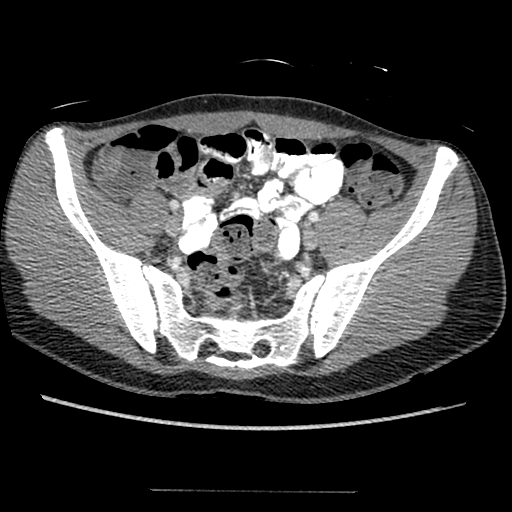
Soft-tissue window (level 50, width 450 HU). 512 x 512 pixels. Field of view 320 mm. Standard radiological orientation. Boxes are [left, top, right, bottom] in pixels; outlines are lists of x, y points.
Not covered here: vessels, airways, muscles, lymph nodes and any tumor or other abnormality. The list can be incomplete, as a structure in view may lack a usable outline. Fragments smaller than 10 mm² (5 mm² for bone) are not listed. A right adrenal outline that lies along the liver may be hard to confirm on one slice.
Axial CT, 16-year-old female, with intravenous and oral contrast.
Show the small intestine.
Outline 242,128 308,142 329,139 337,147 337,158 343,168 341,187 334,196 299,219 298,248 287,258 283,259 278,250 279,229 275,218 270,215 254,217 244,212 219,221 205,246 187,252 179,246 182,205 196,188 197,181 193,175 183,173 166,187 160,187 154,166 156,155 172,148 185,136 203,136; 58.4 cm².
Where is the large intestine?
Outline 147,123 166,125 181,133 179,140 173,146 162,149 153,156 154,183 124,199 101,191 92,179 92,164 97,151 113,138; [170, 175, 194, 195]; outline 239,214 254,219 268,217 275,222 275,249 279,260 269,266 251,259 241,261 239,265 244,276 239,286 242,294 240,304 232,310 211,310 194,285 187,271 185,258 193,251 206,250 216,226; outline 349,140 359,140 375,145 387,152 396,161 401,173 402,188 392,201 380,207 365,208 347,190 346,173 338,150 341,144; 51.9 cm².
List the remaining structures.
Bones: outline 54,128 62,131 78,201 98,239 110,249 168,275 180,290 182,306 190,316 205,314 211,318 239,322 282,318 293,308 295,296 308,283 319,280 333,268 372,257 410,218 428,181 438,149 450,149 456,155 457,163 443,183 431,218 418,234 379,265 357,309 331,349 317,356 314,337 309,333 300,344 293,362 243,368 217,365 208,358 215,356 236,362 252,356 263,357 270,350 263,341 255,342 247,353 224,350 210,340 200,347 194,359 189,360 178,354 159,329 153,332 155,350 152,352 134,338 114,302 96,253 59,203 54,161 46,141 47,133
Skin surface: outline 200,94 308,99 334,106 393,132 439,140 460,150 475,170 487,196 503,261 507,301 492,336 476,349 395,387 324,403 284,403 222,393 196,397 136,393 93,379 21,341 12,330 1,297 1,213 29,139 52,122 109,120